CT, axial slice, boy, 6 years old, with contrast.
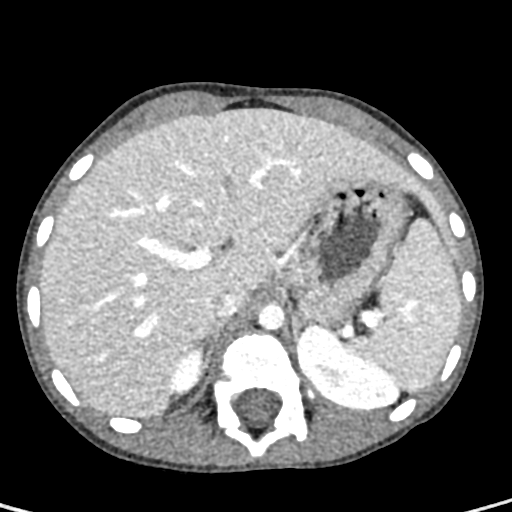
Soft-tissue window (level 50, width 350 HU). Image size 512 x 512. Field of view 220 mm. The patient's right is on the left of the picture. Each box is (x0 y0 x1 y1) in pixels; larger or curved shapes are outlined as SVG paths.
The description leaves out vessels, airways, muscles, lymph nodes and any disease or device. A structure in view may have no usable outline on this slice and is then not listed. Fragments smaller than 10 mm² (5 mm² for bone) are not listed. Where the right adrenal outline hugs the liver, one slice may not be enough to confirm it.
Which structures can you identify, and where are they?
- Liver: outline M246 109L282 111L319 120L352 134L392 159L420 182L439 205L455 240L459 262L449 250L430 212L416 195L377 179L342 180L325 191L306 220L284 243L273 271L263 283L247 293L229 292L220 297L210 326L173 364L168 378L167 403L161 411L148 416H125L103 411L87 401L64 377L46 338L41 276L58 215L83 178L105 156L129 139L180 118Z; about 112.3 cm² on this slice
- Right kidney: (170 348 202 393); about 1.9 cm² on this slice
- Right adrenal gland: outline M218 321H220L223 324L210 352L208 365L206 368H204L203 365L206 353L212 337L211 336L206 343L205 338L215 323Z
- Spinal canal: (236 389 278 425)
- Pancreas: (289 247 304 290)
- Left adrenal gland: (291 314 307 342)
- Left kidney: outline M311 326L329 330L344 344L378 365L396 385L397 397L386 405L358 408L323 396L306 377L298 359L299 338Z; about 9.6 cm² on this slice
- Stomach: outline M352 180L377 182L399 191L405 201L403 222L368 293L334 321L312 323L303 318L298 305L306 283V248L327 195L338 184Z; about 19.0 cm² on this slice
- Spleen: outline M420 217L431 223L451 260L459 285L460 314L453 341L435 376L422 388L407 391L379 363L348 341L358 336H369L384 322L379 301L384 280L402 240L412 223Z; about 20.1 cm² on this slice
- Skeleton: (27 287 40 326); (36 216 53 245); (52 369 79 405); (69 154 92 180); (110 417 140 433); outline M253 334L273 337L286 352L291 368L299 379L298 390L306 426L304 439L300 441L293 433H289L270 443L261 455L255 456L218 423L215 395V385L219 381L228 382L231 379L222 367L228 347L238 338Z with a hole M254 386L278 392L283 401L274 422L276 429L258 442L237 428L239 421L229 404L235 393Z; (308 390 313 397); (390 399 415 421); (408 153 432 179); (441 345 460 380); (449 213 464 236); (462 271 475 300)
- Outer skin contour: outline M200 81L330 90L377 108L428 150L447 175L470 217L482 263L483 303L477 336L463 376L448 401L432 417L390 445L351 463L324 470L272 469L235 475L171 473L126 463L105 453L77 432L52 405L31 368L18 322L16 282L24 237L44 190L74 149L124 102L158 86Z